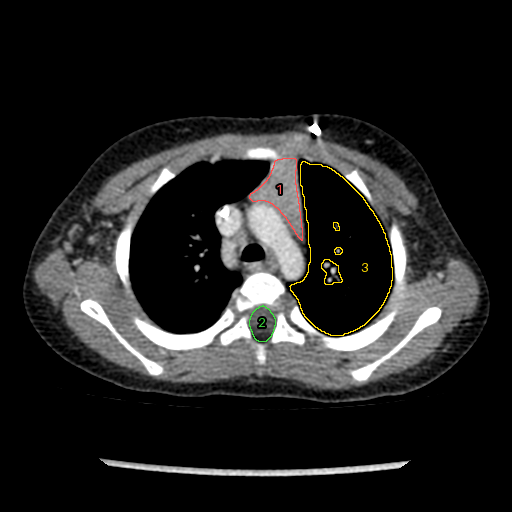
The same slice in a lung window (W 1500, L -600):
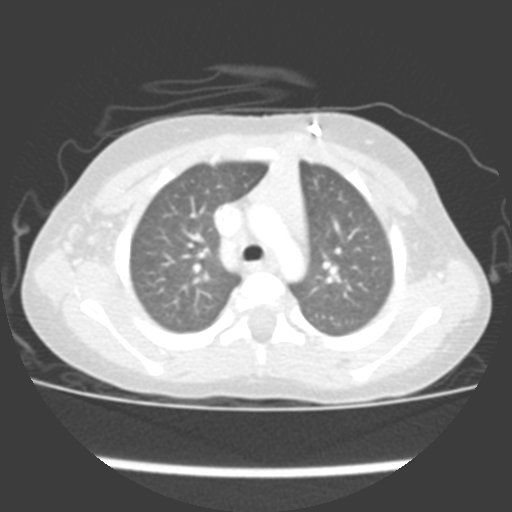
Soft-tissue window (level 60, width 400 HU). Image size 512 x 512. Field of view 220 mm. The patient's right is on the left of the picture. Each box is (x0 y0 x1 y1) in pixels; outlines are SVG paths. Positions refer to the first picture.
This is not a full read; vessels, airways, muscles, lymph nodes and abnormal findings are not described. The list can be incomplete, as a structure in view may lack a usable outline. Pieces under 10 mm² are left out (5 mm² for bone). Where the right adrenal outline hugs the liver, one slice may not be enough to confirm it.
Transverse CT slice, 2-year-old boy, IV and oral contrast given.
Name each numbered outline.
1: thymus
2: spinal canal
3: left lung
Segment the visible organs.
[{"structure": "right lung", "location": ["outline M221 162H263L267 167L253 188L234 201L222 203L212 215L219 235L217 257L228 272L237 274L240 279L210 325L198 331H173L153 319L136 294L130 274L132 238L148 205L169 182L196 164L214 166Z"], "area": "25.2 cm²"},
{"structure": "esophagus", "location": ["(245 260 278 272)"]},
{"structure": "spinal canal", "location": ["outline M262 305L268 308L275 318L273 332L266 341L256 340L249 326V319L252 312Z"]},
{"structure": "thymus", "location": ["outline M282 158L296 159L295 183L302 227V240L297 236L286 218L271 203L264 200L252 201L249 198L250 193L256 190L267 179L274 161Z"], "area": "3.8 cm²"},
{"structure": "left lung", "location": ["outline M302 161L331 168L363 197L385 233L391 254L392 280L383 304L364 325L343 335H330L315 327L302 313L289 286L304 278L310 261L308 223L300 185Z with a hole M325 259L338 266L340 282H324L326 272L321 264Z"], "area": "21.6 cm²"},
{"structure": "bones", "location": ["outline M87 299L95 301L101 307L115 331L132 348L146 359L159 365L162 368V371L158 374L150 373L141 360L120 342L107 326L84 312L81 309L80 304Z", "outline M128 227L130 230L129 250L127 260V275L124 282L117 271L115 254L117 241L120 235Z", "outline M228 309L233 314V320L220 330L210 342L200 347L188 349H169L155 343L140 330L135 322V320L138 319L169 334L191 335L203 332L213 326Z", "(151 169 173 191)", "(221 318 250 344)", "outline M261 272L267 273L275 277L283 286V292L271 304L263 302L239 310L237 307L238 298L242 301L248 299L240 291L244 283L250 276Z", "(248 148 276 157)", "(256 345 265 363)", "(272 314 304 344)", "(290 307 316 332)", "outline M394 311L395 313L393 318L386 329L372 342L358 349H334L328 347L323 339L325 337L342 338L356 334L375 324Z", "(346 171 369 197)", "outline M430 307H437L441 311L440 316L434 323L424 327L412 336L396 352L382 361L366 379L358 380L352 375L351 373L353 371L371 364L389 353L406 337L418 318Z", "outline M394 227L399 233L405 253V268L401 280L402 282L400 284L397 282L396 278L394 255L391 242V232Z"]},
{"structure": "skin surface", "location": ["outline M318 114H337L363 120L404 145L424 169L447 216L483 275L488 293L485 323L468 351L445 373L415 391L351 403L237 397L178 398L132 391L108 383L71 364L44 341L34 328L24 304L28 262L54 210L109 146L139 128L173 118Z"]}]